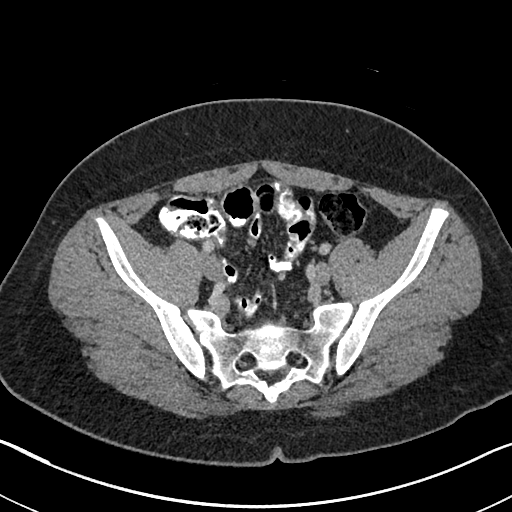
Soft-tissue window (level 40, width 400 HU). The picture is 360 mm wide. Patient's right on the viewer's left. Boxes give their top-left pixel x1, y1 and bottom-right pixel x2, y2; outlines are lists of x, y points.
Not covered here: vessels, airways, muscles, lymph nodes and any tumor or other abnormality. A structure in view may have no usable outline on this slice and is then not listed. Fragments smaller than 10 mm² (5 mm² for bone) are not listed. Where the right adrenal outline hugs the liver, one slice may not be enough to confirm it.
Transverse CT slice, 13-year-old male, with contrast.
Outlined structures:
| Organ or tissue | Where |
|---|---|
| Small intestine | outline [220, 256, 225, 257, 237, 268, 238, 277, 235, 283, 229, 283, 225, 278, 218, 259]; outline [268, 181, 284, 182, 296, 195, 309, 194, 313, 200, 315, 227, 296, 257, 291, 271, 272, 271, 268, 263, 268, 255, 273, 254, 280, 258, 288, 242, 286, 225, 278, 214, 260, 215, 262, 230, 253, 249, 246, 242, 250, 225, 233, 227, 219, 206, 220, 199, 231, 187, 246, 182, 254, 191, 261, 183]; outline [259, 287, 263, 291, 259, 307, 252, 319, 250, 321, 246, 321, 232, 304, 230, 299, 231, 297, 239, 294, 243, 294, 250, 298] |
| Large intestine | outline [175, 195, 210, 195, 216, 199, 217, 207, 226, 225, 227, 243, 224, 248, 219, 248, 207, 238, 187, 240, 175, 237, 162, 227, 158, 218, 159, 212, 165, 201]; x1=317 y1=191 x2=367 y2=238 |
| Bones | outline [99, 218, 107, 223, 117, 238, 140, 281, 179, 309, 181, 318, 198, 343, 200, 331, 188, 314, 190, 310, 211, 312, 219, 319, 225, 333, 243, 334, 265, 326, 308, 330, 315, 324, 314, 311, 319, 306, 350, 304, 351, 313, 347, 321, 328, 346, 327, 366, 319, 381, 308, 378, 294, 381, 273, 401, 250, 383, 233, 383, 225, 387, 213, 371, 212, 353, 201, 343, 204, 372, 202, 377, 195, 375, 172, 349, 154, 309, 116, 271, 97, 221] with a hole [245, 350, 251, 351, 259, 360, 259, 366, 265, 369, 282, 365, 288, 351, 305, 356, 308, 366, 304, 370, 293, 368, 282, 381, 268, 386, 251, 370, 240, 372, 233, 367, 237, 354]; outline [435, 208, 444, 210, 447, 215, 437, 233, 425, 264, 419, 273, 380, 310, 360, 352, 349, 367, 344, 372, 339, 373, 336, 369, 338, 344, 351, 325, 360, 304, 385, 291, 398, 280, 410, 262, 431, 212] |
| Skin surface | outline [236, 98, 317, 100, 378, 114, 417, 135, 475, 185, 511, 245, 509, 396, 465, 415, 440, 431, 399, 445, 298, 463, 276, 461, 259, 467, 222, 467, 153, 457, 104, 443, 32, 409, 1, 385, 1, 278, 13, 264, 61, 181, 99, 146, 138, 124, 193, 104] |